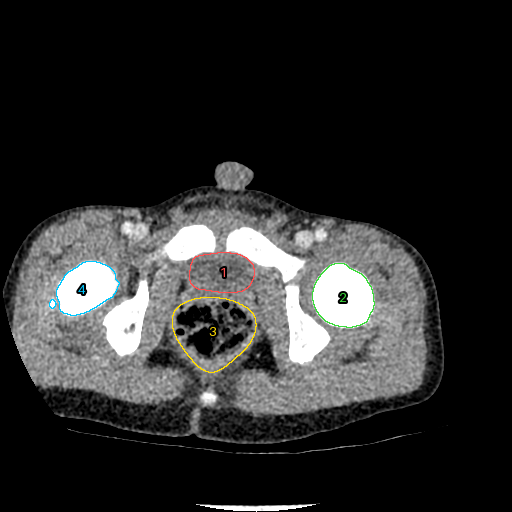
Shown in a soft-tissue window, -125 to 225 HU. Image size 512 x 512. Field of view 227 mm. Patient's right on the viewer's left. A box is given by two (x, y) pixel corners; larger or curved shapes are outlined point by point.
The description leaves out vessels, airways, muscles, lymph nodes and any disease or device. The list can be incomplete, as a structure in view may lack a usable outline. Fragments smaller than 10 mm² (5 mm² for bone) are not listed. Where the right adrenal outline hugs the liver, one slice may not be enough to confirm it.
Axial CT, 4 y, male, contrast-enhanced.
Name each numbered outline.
1: urinary bladder
2: left proximal femur
3: rectum
4: right proximal femur
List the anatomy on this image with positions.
[{"structure": "urinary bladder", "location": ["(189, 252)-(254, 292)"]},
{"structure": "rectum", "location": ["outline (200, 297) (233, 300) (247, 307) (255, 317) (255, 332) (250, 343) (231, 362) (214, 372) (205, 371) (192, 361) (176, 339) (172, 328) (174, 310) (180, 304)"]},
{"structure": "right proximal femur", "location": ["(49, 299)-(56, 308)", "(56, 261)-(119, 315)"]},
{"structure": "left proximal femur", "location": ["outline (334, 263) (344, 263) (361, 273) (371, 286) (374, 301) (373, 309) (367, 321) (360, 325) (352, 327) (334, 325) (325, 321) (314, 307) (312, 300) (314, 284) (320, 274)"]},
{"structure": "other bones", "location": ["outline (142, 282) (145, 282) (147, 285) (148, 299) (139, 342) (133, 351) (121, 355) (112, 347) (106, 337) (104, 318) (113, 308) (132, 298)", "(164, 225)-(215, 259)", "outline (240, 228) (250, 228) (260, 233) (276, 247) (300, 260) (302, 265) (296, 273) (286, 281) (276, 267) (260, 265) (238, 252) (228, 250) (226, 247) (226, 240) (229, 234)", "outline (290, 285) (295, 286) (298, 290) (298, 301) (303, 312) (320, 325) (329, 337) (325, 346) (310, 360) (303, 363) (293, 361) (289, 355) (290, 331) (286, 313) (286, 288)"]},
{"structure": "skin surface", "location": ["outline (226, 164) (241, 166) (262, 190) (292, 205) (381, 227) (405, 240) (420, 254) (435, 285) (443, 339) (442, 373) (430, 395) (413, 405) (331, 431) (268, 446) (133, 433) (64, 416) (49, 404) (24, 363) (1, 301) (1, 284) (23, 241) (41, 222) (64, 210) (92, 205) (153, 204) (203, 184)"]}]